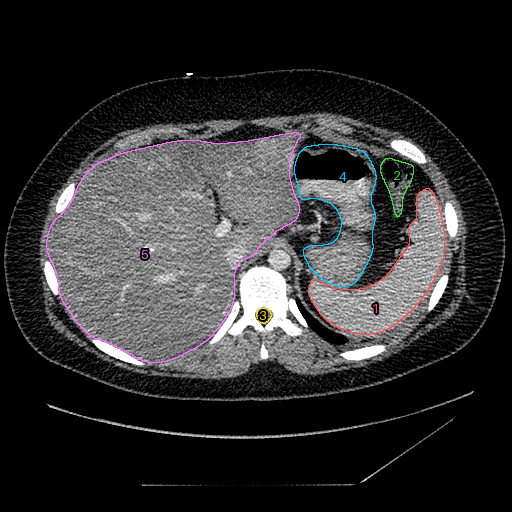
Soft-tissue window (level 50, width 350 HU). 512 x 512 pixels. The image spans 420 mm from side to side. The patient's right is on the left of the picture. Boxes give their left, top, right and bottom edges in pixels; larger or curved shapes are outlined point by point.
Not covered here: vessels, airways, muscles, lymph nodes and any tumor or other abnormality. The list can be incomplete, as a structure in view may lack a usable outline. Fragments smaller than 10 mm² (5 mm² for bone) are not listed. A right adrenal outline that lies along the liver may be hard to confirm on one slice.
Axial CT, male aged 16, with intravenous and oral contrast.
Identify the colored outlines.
1: spleen
2: large intestine
3: spinal canal
4: stomach
5: liver
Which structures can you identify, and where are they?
Spinal canal: left=256, top=308, right=271, bottom=323
Left lung: outline (302, 310) (307, 312) (324, 328) (335, 334) (341, 335) (344, 338) (344, 341) (341, 343) (335, 343) (323, 337) (308, 323) (303, 315)
Liver: outline (292, 132) (300, 134) (289, 159) (289, 177) (299, 205) (298, 215) (262, 243) (253, 255) (239, 262) (234, 273) (231, 308) (206, 341) (173, 359) (147, 362) (92, 337) (76, 322) (60, 297) (46, 239) (52, 222) (69, 204) (88, 170) (117, 154) (171, 141) (227, 143)
Spleen: outline (425, 188) (429, 188) (436, 198) (444, 230) (443, 260) (426, 293) (402, 319) (380, 332) (354, 333) (327, 321) (310, 299) (310, 281) (317, 279) (334, 288) (358, 289) (383, 278) (409, 243) (408, 227) (416, 218) (416, 197)
Stomach: outline (318, 144) (357, 148) (367, 155) (375, 170) (376, 179) (371, 193) (375, 212) (373, 248) (362, 273) (348, 286) (334, 285) (319, 277) (303, 255) (307, 246) (332, 242) (341, 226) (340, 216) (330, 203) (317, 198) (302, 199) (298, 191) (294, 174) (298, 153) (306, 146)
Large intestine: outline (385, 158) (392, 158) (411, 164) (413, 166) (412, 178) (403, 195) (401, 213) (397, 217) (394, 212) (389, 191) (380, 172) (380, 165)
Bones: outline (46, 263) (49, 263) (55, 275) (57, 283) (57, 291) (55, 293) (50, 288) (46, 279) (46, 275) (44, 272) (44, 267); outline (70, 185) (73, 186) (73, 194) (66, 206) (61, 211) (57, 211) (56, 205) (58, 200) (66, 188); outline (95, 340) (99, 340) (117, 348) (137, 360) (139, 363) (124, 361) (106, 353) (95, 344); outline (255, 267) (273, 270) (284, 279) (285, 295) (295, 303) (305, 324) (303, 325) (288, 309) (285, 317) (299, 329) (296, 335) (289, 335) (277, 325) (271, 329) (264, 328) (261, 330) (247, 325) (240, 333) (226, 332) (218, 340) (213, 341) (234, 304) (239, 304) (234, 321) (236, 322) (244, 314) (240, 284) (244, 274) with a hole (263, 305) (273, 312) (273, 317) (264, 327) (254, 315) (256, 310); left=261, top=347, right=267, bottom=357; left=343, top=346, right=383, bottom=359; outline (394, 141) (404, 141) (410, 143) (420, 151) (425, 160) (423, 162) (419, 162) (401, 153) (392, 146) (392, 143); outline (444, 276) (447, 278) (447, 282) (443, 292) (437, 302) (430, 308) (429, 306) (432, 292) (436, 284); left=445, top=203, right=457, bottom=235
Skin surface: outline (293, 68) (340, 72) (401, 92) (435, 115) (479, 164) (493, 188) (501, 211) (505, 255) (497, 294) (475, 336) (446, 359) (376, 387) (328, 397) (273, 403) (203, 403) (141, 397) (102, 385) (45, 359) (27, 341) (12, 312) (2, 268) (2, 251) (16, 202) (58, 139) (99, 102) (133, 86) (179, 76) (233, 76)